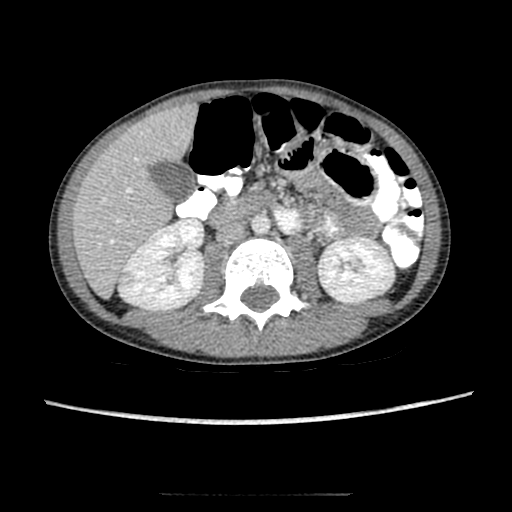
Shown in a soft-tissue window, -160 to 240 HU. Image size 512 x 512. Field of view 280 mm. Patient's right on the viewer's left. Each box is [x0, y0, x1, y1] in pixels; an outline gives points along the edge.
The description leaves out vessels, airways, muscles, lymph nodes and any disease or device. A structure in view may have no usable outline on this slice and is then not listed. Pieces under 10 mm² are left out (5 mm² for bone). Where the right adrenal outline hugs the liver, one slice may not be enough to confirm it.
Axial CT image, boy aged 8, IV and oral contrast given.
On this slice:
Liver: outline 193,102 197,102 197,112 189,144 181,159 154,161 148,168 149,177 158,191 173,204 171,217 128,255 112,293 102,298 88,283 74,242 74,213 84,180 100,155 131,126 153,114. Right kidney: outline 189,217 198,218 204,229 203,242 197,248 203,255 204,268 196,295 181,307 168,311 152,311 127,302 118,291 118,281 128,259 155,233. Gallbladder: [150, 162, 194, 201]. The large intestine is at outline 254,91 311,100 326,110 313,131 283,145 273,154 271,171 267,175 256,178 239,195 216,202 205,220 196,215 179,215 176,212 178,205 196,190 197,177 185,156 194,139 202,102; outline 385,142 394,148 407,164 421,191 424,205 425,227 420,253 415,263 406,269 400,269 396,265 391,248 383,238 386,226 404,209 407,203 402,182 384,151 383,145. Duodenum: outline 266,200 270,201 272,204 270,206 258,209 219,227 213,227 210,224 210,217 212,214 216,212 221,210 237,208 253,202. Small intestine: outline 334,108 356,118 376,135 404,202 377,236 347,234 326,240 307,234 282,233 276,226 274,209 293,200 297,192 277,173 274,161 283,149 312,134. Left kidney at outline 352,236 368,238 381,244 391,258 395,278 391,285 376,297 343,302 332,297 322,287 318,276 318,264 324,249 329,244. Skeleton: outline 251,239 272,241 285,250 293,276 288,286 289,295 295,296 303,304 298,310 292,308 287,316 273,313 261,328 246,313 241,313 232,320 227,314 207,312 203,308 223,295 226,264 233,251 with a hole 260,276 265,284 272,285 280,294 280,298 261,313 252,311 240,301 241,293. Outer skin contour at outline 232,80 292,80 327,88 388,119 424,156 445,199 450,228 449,255 437,289 405,323 366,345 327,359 280,365 207,365 165,357 122,343 91,326 70,305 54,275 48,235 56,193 73,161 103,129 146,102 186,86.